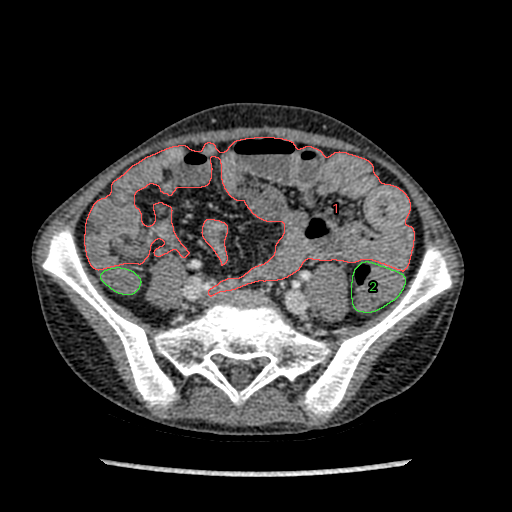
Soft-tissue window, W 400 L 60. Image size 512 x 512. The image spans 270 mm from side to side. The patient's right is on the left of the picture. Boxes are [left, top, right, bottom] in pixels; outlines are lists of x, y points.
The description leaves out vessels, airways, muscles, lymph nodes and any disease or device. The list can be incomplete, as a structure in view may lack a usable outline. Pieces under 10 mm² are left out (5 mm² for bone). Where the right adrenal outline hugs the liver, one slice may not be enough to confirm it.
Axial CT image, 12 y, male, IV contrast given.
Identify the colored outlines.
1: small intestine
2: large intestine
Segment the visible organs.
Small intestine: outline 254,137 286,139 298,149 311,146 326,157 339,151 368,160 382,183 398,187 409,199 410,210 405,223 413,228 414,240 407,267 402,271 371,259 347,262 308,258 298,270 282,279 259,280 210,296 208,290 220,281 238,278 266,262 274,254 275,245 284,232 281,221 257,217 243,200 236,200 228,194 221,179 220,160 214,156 210,158 211,178 205,186 177,187 168,195 150,183 134,195 134,204 147,226 155,220 153,204 162,202 171,207 173,230 189,252 185,257 175,249 160,256 154,255 154,250 164,243 158,238 140,264 124,263 98,270 90,265 84,245 88,214 97,200 110,193 112,182 132,165 172,146 185,145 200,151 205,143 210,142 223,152 236,140; outline 206,219 219,220 227,225 227,233 224,240 227,260 222,265 213,249 202,236 202,226; about 79.1 cm² on this slice
Large intestine: outline 115,267 131,270 138,275 141,282 139,288 134,293 118,293 111,289 101,280 100,274 104,270; outline 365,261 395,270 405,277 405,284 399,295 383,307 371,312 356,310 352,304 351,298 351,282 354,269 361,262; about 8.3 cm² on this slice
Skeleton: outline 66,231 71,236 81,267 97,293 114,312 144,331 155,362 174,388 172,398 165,404 153,404 138,390 122,340 109,322 63,279 44,268 51,241 54,236; outline 215,306 240,310 271,309 292,330 322,343 328,351 320,361 292,380 280,374 245,399 234,402 201,373 182,373 156,348 157,336 201,319 with a hole 214,353 236,359 267,356 271,361 238,394 209,358; outline 432,248 445,262 450,285 415,307 368,346 359,359 342,398 331,410 313,411 316,408 308,407 305,402 306,393 328,368 341,344 372,328 394,310 409,291 426,253
Outer skin contour: outline 239,102 312,109 347,124 367,137 402,166 427,193 446,221 461,253 461,290 445,339 428,369 405,391 338,427 294,435 241,437 185,431 148,421 116,406 85,384 59,353 44,321 32,267 32,247 45,219 95,175 162,129 201,110